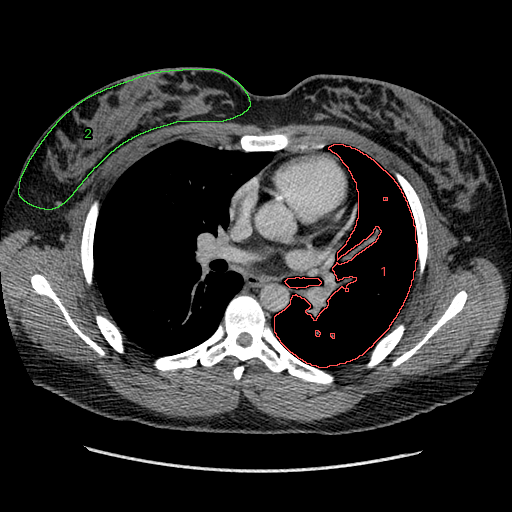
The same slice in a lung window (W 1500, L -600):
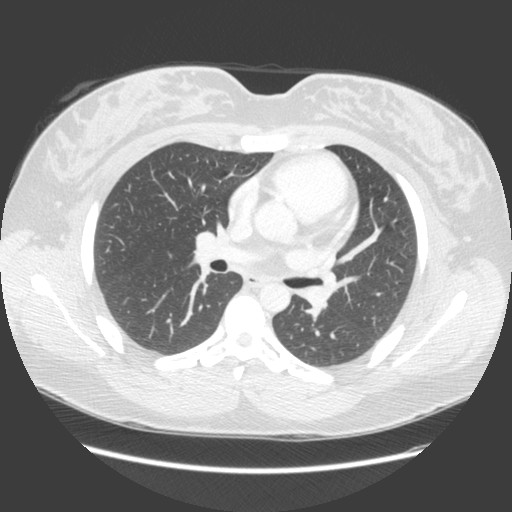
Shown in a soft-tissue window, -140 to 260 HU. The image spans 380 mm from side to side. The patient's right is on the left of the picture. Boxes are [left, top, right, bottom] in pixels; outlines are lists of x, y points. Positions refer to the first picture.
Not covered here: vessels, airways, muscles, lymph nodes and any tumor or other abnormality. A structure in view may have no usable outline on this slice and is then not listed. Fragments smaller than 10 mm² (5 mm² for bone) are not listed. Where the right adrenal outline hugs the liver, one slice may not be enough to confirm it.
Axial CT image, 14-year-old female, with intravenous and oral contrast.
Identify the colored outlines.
1: left lung
2: right breast
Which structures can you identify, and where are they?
| Organ or tissue | Where |
|---|---|
| Vertebral canal | [236, 334, 251, 345] |
| Right lung | outline 174,142 253,153 255,172 231,194 227,225 223,227 218,223 215,233 202,231 195,237 193,261 201,272 189,292 189,306 180,325 192,315 192,304 200,283 202,291 206,292 206,277 215,271 210,266 215,260 223,260 227,272 236,272 241,277 241,287 228,301 215,330 206,339 178,353 164,355 139,345 126,334 110,312 94,271 94,236 102,205 120,177 151,152 |
| Left lung | outline 333,144 350,146 366,154 397,183 413,218 417,259 407,296 389,328 357,358 318,367 298,358 280,342 274,332 274,316 296,294 310,304 305,311 315,320 327,306 330,296 356,279 350,276 337,280 332,267 336,262 340,264 350,260 374,242 381,231 376,226 366,239 337,260 337,252 356,224 358,192 348,168 328,149; [284, 277, 321, 288] |
| Heart | outline 307,150 332,154 344,165 357,196 355,217 345,242 326,261 292,275 269,275 242,263 232,253 226,234 230,204 240,187 262,168 280,156 |
| Esophagus | [243, 271, 269, 287] |
| Right breast | outline 182,69 214,69 228,75 243,87 250,106 242,114 223,121 177,121 129,139 95,167 58,207 39,208 19,196 20,177 29,159 56,122 76,104 139,76 |
| Left breast | outline 330,76 370,80 406,90 449,113 476,139 491,164 500,185 500,210 479,225 456,225 438,205 418,170 391,148 348,127 291,119 289,103 296,88 313,78 |
| Bone | outline 36,274 44,277 71,320 85,336 94,342 103,351 102,355 87,343 71,327 66,320 63,312 52,298 44,294 40,294 34,289 31,283 31,278; outline 94,205 96,206 97,211 92,240 91,279 88,282 82,267 81,244 86,219; outline 99,316 107,320 118,331 122,347 122,350 120,352 109,343 101,332 97,323 97,318; outline 240,296 248,296 259,305 263,313 264,328 269,329 290,354 304,364 327,374 331,380 328,383 308,381 292,375 287,368 275,372 258,357 241,360 231,354 225,355 210,367 203,365 198,358 191,367 173,370 158,368 156,363 160,358 195,348 210,339 220,326 222,335 205,350 208,351 221,343 227,337 227,309 230,303 with a hole 243,331 252,337 251,345 246,348 236,343 237,336 with a hole 262,336 280,353 279,357 263,343; [233, 367, 243, 379]; [241, 134, 287, 150]; outline 400,326 403,330 397,343 383,359 376,364 370,366 369,364 377,345; outline 461,291 465,292 466,294 466,299 462,308 455,315 441,325 414,353 395,366 393,363 406,352 414,348 425,337 444,314 455,296; outline 399,175 410,185 415,192 423,212 427,233 427,254 423,268 420,262 416,222 408,198 398,179 |
| Body surface (skin) | outline 184,66 220,70 250,92 261,96 281,94 320,74 381,80 429,98 473,131 493,162 509,214 511,272 510,293 493,349 479,379 465,397 398,425 364,433 262,435 180,431 114,421 84,411 36,383 14,338 0,282 1,219 22,166 44,131 88,94 134,74 |